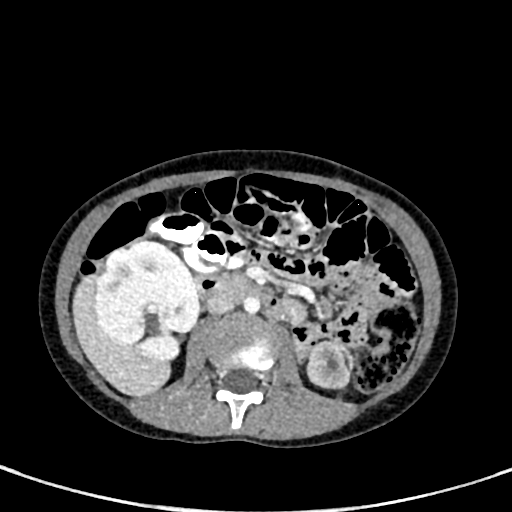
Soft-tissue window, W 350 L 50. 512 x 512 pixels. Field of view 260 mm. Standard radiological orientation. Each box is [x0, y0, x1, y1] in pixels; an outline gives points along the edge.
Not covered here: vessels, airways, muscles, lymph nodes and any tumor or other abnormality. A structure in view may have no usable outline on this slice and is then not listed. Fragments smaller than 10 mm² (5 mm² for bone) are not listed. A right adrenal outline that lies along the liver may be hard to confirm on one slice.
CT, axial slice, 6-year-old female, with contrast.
On this slice:
| Structure | Location |
|---|---|
| Spinal canal | outline 234,367 247,368 252,371 259,380 259,387 249,393 239,395 225,388 222,383 224,377 227,372 |
| Liver | outline 86,278 95,282 93,310 104,334 116,342 136,347 148,358 169,361 169,378 157,390 144,395 123,393 101,375 85,354 75,330 74,294 79,283 |
| Pancreas | [230, 270, 249, 287] |
| Duodenum | outline 196,275 210,275 225,278 228,279 234,287 239,289 244,289 249,284 252,284 267,293 270,298 263,304 260,299 254,295 247,296 239,305 215,296 208,297 204,301 202,301 198,296 196,282 194,279 194,276 |
| Small intestine | outline 248,171 331,186 362,199 388,225 406,254 417,278 418,291 411,297 378,306 368,320 366,330 369,338 366,342 340,347 330,341 320,341 309,351 307,361 298,365 290,328 282,321 266,317 261,308 273,296 288,295 306,302 314,316 323,322 340,313 345,299 275,275 261,265 247,265 223,273 193,273 175,242 149,232 152,221 178,209 178,199 188,187 |
| Large intestine | outline 153,190 164,192 168,200 168,207 164,213 147,224 147,237 128,247 113,249 106,256 104,267 95,278 90,276 81,278 77,270 82,254 90,237 105,216 123,201; outline 404,300 411,301 421,316 421,328 415,347 404,368 391,382 373,394 362,393 353,384 354,361 347,347 363,345 370,339 368,324 379,307 |
| Right kidney | outline 144,241 160,244 175,254 195,284 197,318 189,330 170,332 179,347 173,358 150,357 136,345 112,339 96,317 96,281 105,269 108,256 117,249 127,249 |
| Left kidney | outline 322,342 334,344 343,354 349,379 341,388 323,387 313,383 308,378 307,363 310,352 |
| Skeleton | outline 220,390 226,390 234,394 260,392 262,395 262,399 259,403 250,403 245,408 239,427 234,428 232,427 232,413 230,405 227,401 219,400 216,397 216,394; outline 256,345 263,347 266,350 264,352 264,355 272,361 271,365 266,369 257,369 251,367 244,363 238,355 242,351 247,351 |
| Outer skin contour | outline 225,149 288,150 343,164 403,194 438,231 451,259 457,283 453,338 431,384 396,418 355,437 309,447 270,447 240,441 169,441 133,433 107,420 90,408 60,374 42,334 38,293 44,259 62,225 88,199 123,178 180,156 |